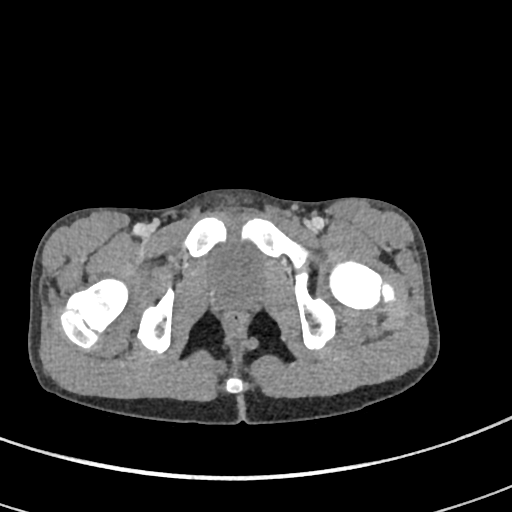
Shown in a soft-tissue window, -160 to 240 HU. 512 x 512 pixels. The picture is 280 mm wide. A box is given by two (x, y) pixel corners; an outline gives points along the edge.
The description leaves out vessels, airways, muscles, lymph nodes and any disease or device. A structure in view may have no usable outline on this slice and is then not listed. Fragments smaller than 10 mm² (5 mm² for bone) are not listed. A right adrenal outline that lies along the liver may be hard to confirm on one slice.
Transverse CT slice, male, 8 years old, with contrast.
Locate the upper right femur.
Outline (108, 278) (118, 279) (127, 286) (127, 301) (121, 312) (103, 330) (95, 332) (98, 335) (97, 340) (88, 348) (84, 348) (67, 336) (61, 316) (65, 312) (67, 302) (72, 295); area 9.0 cm².
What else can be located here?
Bladder: outline (231, 239) (248, 240) (255, 246) (260, 255) (260, 296) (258, 302) (248, 308) (219, 307) (212, 300) (213, 254) (220, 244); area 9.5 cm²
Rectum: (221, 310)-(249, 343); area 2.0 cm²
Upper left femur: (329, 261)-(395, 309); area 6.9 cm²
Remaining bones: (138, 290)-(173, 352); (185, 218)-(225, 256); (227, 379)-(241, 391); outline (257, 218) (266, 220) (273, 224) (283, 234) (305, 251) (305, 259) (299, 267) (294, 264) (287, 254) (282, 253) (277, 256) (268, 255) (262, 251) (252, 240) (242, 235) (244, 226) (249, 221); outline (301, 273) (304, 273) (307, 276) (306, 289) (308, 294) (313, 299) (320, 299) (326, 303) (335, 317) (335, 328) (332, 336) (319, 348) (309, 348) (304, 343) (300, 313) (296, 300) (296, 278)
Body surface (skin): outline (224, 188) (255, 190) (292, 201) (370, 198) (402, 210) (416, 225) (429, 263) (430, 286) (439, 328) (439, 349) (431, 368) (410, 389) (358, 411) (277, 425) (147, 421) (91, 409) (47, 391) (36, 378) (28, 355) (30, 276) (36, 250) (46, 231) (63, 216) (78, 210) (102, 206) (160, 209) (203, 192)